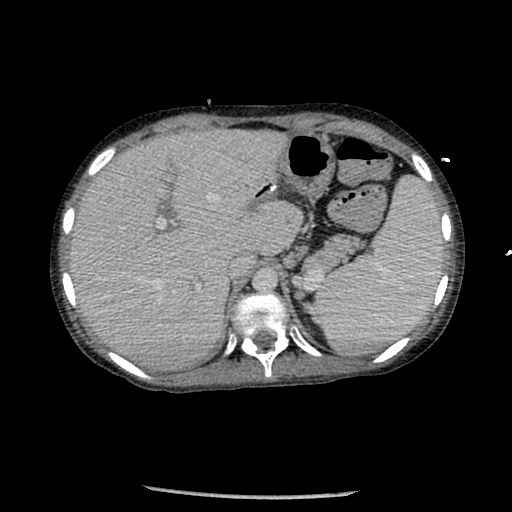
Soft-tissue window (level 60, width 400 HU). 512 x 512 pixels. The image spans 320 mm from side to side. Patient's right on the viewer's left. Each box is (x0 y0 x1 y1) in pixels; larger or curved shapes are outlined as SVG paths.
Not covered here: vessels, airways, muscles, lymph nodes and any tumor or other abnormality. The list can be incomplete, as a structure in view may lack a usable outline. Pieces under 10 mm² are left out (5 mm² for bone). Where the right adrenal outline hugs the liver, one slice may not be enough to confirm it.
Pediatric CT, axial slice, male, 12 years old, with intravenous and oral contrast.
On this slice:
Liver: outline M204 129H257L284 133L273 181L269 189L255 199V205L259 206L270 198L285 202L301 210L302 221L291 242L281 251L273 254L248 251L231 258L222 327L212 350L189 367L153 370L115 352L87 323L71 276L75 218L88 186L116 156L164 134Z. The spinal canal is at (253 330 275 346). The stomach is at outline M300 130L310 131L321 136L330 146L335 156L333 175L326 188L315 198L307 197L291 186L282 173V156L288 139L293 133Z. Left adrenal gland: (292 289 312 313). Pancreas: outline M341 233L357 238H365L368 241L367 245L364 248L347 255L328 271H324L317 267L301 268L304 260L312 253L320 249L323 246L326 238Z. Spleen: outline M403 175H412L422 181L435 200L443 246L439 283L424 315L410 331L376 351L344 355L330 345L314 313V295L330 273L368 250L387 215L394 186Z. Large intestine at outline M346 136H355L393 155L391 177L385 187L388 200L383 219L377 227L366 232L336 223L326 211L329 199L344 186L335 174L339 165L337 149Z. Skeleton: (63 209 74 232); (63 273 75 305); outline M110 149L113 150L110 159L95 173H89L90 167L96 158L103 152Z; outline M111 352L135 366L147 377H142L132 373L117 364L109 355Z; (226 333 236 353); outline M252 296H272L279 301L283 308V315L280 320L284 327L285 337L288 341L287 345L272 360L270 365L271 374L269 376L265 374V367L260 360L256 356L247 353L242 347L244 339L247 337L257 348L255 351L257 354H265L275 349V343L278 338L277 332L269 327L254 331L250 334H247L242 329L241 320L237 318L241 315L238 306L243 300Z; outline M295 327L301 337L315 349L320 354L319 355H313L297 344L291 335V331Z; outline M404 338L408 339L405 345L400 350L382 361H375L390 346Z; (412 155 431 180); (434 276 447 304); (441 214 450 239). Outer skin contour at outline M307 102H336L377 112L401 127L439 164L459 210L465 243L459 294L441 334L415 359L392 371L312 385L186 393L153 391L115 375L87 357L68 332L54 299L50 282V244L62 195L91 150L120 125L157 110L205 103Z.